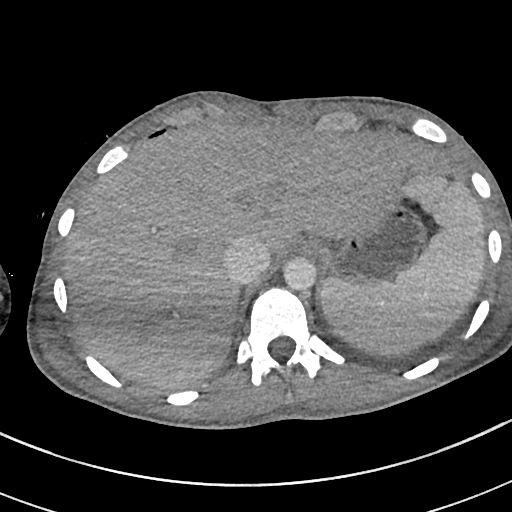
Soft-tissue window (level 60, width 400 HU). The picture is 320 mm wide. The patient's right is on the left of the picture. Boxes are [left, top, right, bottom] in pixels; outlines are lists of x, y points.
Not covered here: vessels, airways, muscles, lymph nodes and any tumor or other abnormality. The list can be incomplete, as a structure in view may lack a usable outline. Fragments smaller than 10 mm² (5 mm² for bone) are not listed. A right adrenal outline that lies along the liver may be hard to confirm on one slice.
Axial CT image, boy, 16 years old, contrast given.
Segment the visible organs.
Spinal canal: [270, 337, 292, 359]
Liver: outline 216,125 291,127 324,132 404,132 445,154 460,165 467,176 464,181 435,172 412,174 398,187 401,196 391,210 373,227 356,235 333,239 308,229 302,230 255,278 242,286 231,343 215,371 202,379 173,388 133,383 108,369 88,349 78,331 65,279 66,256 74,224 80,208 96,186 147,142 179,128
Spleen: outline 417,174 435,174 448,181 458,180 471,192 484,225 484,266 467,306 445,332 403,355 375,355 350,345 330,325 322,306 322,284 328,277 348,283 382,284 398,278 417,262 441,228 421,204 400,188
Stomach: outline 398,205 410,208 426,229 423,247 414,262 397,276 384,281 357,282 332,276 327,270 328,255 332,248 347,239 369,232
Bones: [53, 278, 66, 311]; [58, 209, 74, 235]; outline 88,356 91,356 103,366 119,382 120,385 114,386 99,378 88,367 86,361 86,358; outline 118,146 121,147 127,154 126,157 107,171 103,173 98,172 97,169 103,157 110,150; [167, 391, 197, 405]; outline 276,288 288,291 300,301 305,312 309,336 316,336 340,355 343,358 340,364 320,355 319,368 310,377 300,362 288,365 296,343 289,335 281,333 267,345 267,352 278,366 270,367 263,373 258,385 252,382 253,357 250,356 239,363 239,347 243,341 248,340 256,300 265,292; outline 433,358 436,358 438,360 438,363 431,371 412,379 408,379 404,376 406,372; [413, 119, 446, 142]; outline 483,301 487,301 488,303 488,311 486,316 477,329 466,337 465,336 470,327 474,314 479,305; [472, 173, 489, 197]; [488, 231, 501, 262]
Skin surface: outline 1,271 7,279 11,294 11,311 7,322 1,329 1,326 8,312 8,294 6,284 1,275; outline 197,91 228,92 259,100 377,96 419,106 446,122 481,158 510,207 510,350 456,381 381,411 334,419 285,419 235,429 186,429 141,421 81,400 55,385 32,358 26,335 27,309 50,215 73,177 110,136 151,108